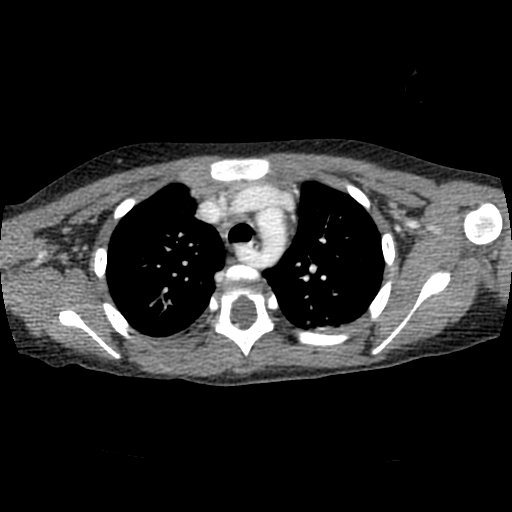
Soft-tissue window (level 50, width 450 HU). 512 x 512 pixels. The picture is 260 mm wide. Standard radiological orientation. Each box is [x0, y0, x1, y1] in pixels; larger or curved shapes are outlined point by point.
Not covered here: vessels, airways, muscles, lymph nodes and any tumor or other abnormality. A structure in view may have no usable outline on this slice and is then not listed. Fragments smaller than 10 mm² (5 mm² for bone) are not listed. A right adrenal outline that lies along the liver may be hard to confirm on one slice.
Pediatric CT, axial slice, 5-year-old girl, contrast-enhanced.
Structures:
| Organ or tissue | Where |
|---|---|
| Right lung | outline 173,184 186,188 185,204 188,209 193,207 192,216 217,233 223,250 223,264 211,276 213,290 207,304 190,323 167,335 151,335 132,325 116,303 106,272 108,251 112,235 122,219 133,208 with a hole 164,285 169,288 167,296 175,306 169,307 158,319 161,304 158,302 151,308 147,304 |
| Spinal canal | [232, 298, 254, 327] |
| Esophagus | [250, 240, 260, 249] |
| Left lung | outline 308,182 321,184 352,198 369,216 379,235 383,259 381,280 366,308 353,319 321,324 307,319 302,325 293,323 282,311 272,286 264,276 266,270 280,262 294,240 300,219 302,188 with a hole 308,255 318,270 308,282 304,282 298,277 307,271 |
| Skeleton | outline 66,310 71,310 77,314 80,319 119,356 115,357 109,353 85,330 80,327 76,327 73,325 64,325 59,320 59,315 60,312; [94, 249, 106, 276]; outline 106,303 119,312 124,318 127,325 125,330 128,336 121,334 112,325 103,306; [114, 199, 134, 217]; [210, 299, 216, 308]; [211, 159, 268, 181]; outline 234,291 246,291 250,294 261,295 264,299 263,304 265,311 272,325 272,328 269,331 263,333 254,341 246,354 232,339 216,330 216,326 220,323 219,316 221,312 221,298 227,293 with a hole 240,293 245,293 254,301 256,305 257,320 247,330 239,330 232,326 229,322 231,302; [227, 266, 257, 279]; [268, 295, 277, 308]; [301, 332, 345, 345]; [347, 186, 369, 206]; outline 389,282 390,291 388,299 381,312 375,318 372,316 370,306 380,290; outline 436,273 449,274 450,279 445,287 437,293 433,293 424,299 413,311 405,324 391,340 378,352 373,353 373,351 391,335 392,332 410,313 416,303 424,284 431,276; [382, 234, 394, 264]; [464, 203, 502, 244] |
| Outer skin contour | outline 300,138 369,142 444,166 479,172 490,176 499,185 510,207 510,303 492,337 465,349 381,369 249,385 206,385 178,379 127,377 72,365 52,365 30,356 19,347 1,304 2,212 73,168 130,144 246,143 |